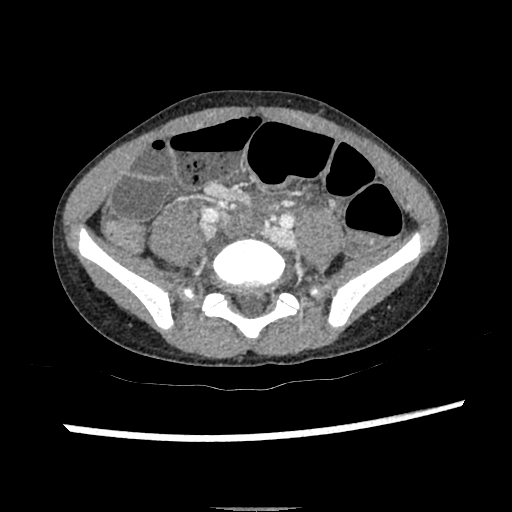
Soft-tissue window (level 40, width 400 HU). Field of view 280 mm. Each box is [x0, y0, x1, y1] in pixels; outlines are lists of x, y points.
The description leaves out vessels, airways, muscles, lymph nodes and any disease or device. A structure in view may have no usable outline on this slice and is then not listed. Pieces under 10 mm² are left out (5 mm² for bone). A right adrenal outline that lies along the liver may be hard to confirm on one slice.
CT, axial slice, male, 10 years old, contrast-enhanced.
Anatomy:
| Structure | Location |
|---|---|
| Small bowel | outline 244,115 262,119 242,150 248,180 229,187 220,180 209,181 199,190 169,199 150,220 109,217 100,229 106,200 130,163 148,143 156,138; outline 299,180 306,182 306,184 298,191 290,191 289,196 282,199 279,205 283,208 291,208 295,204 292,198 303,196 310,188 319,185 323,188 326,196 323,208 304,211 292,210 280,215 269,215 264,219 262,228 251,235 227,237 224,234 223,229 232,218 228,212 234,210 238,203 247,207 251,205 251,197 242,189 243,187 255,184 268,192 276,192 286,189; [334, 198, 343, 213] |
| Large bowel | [104, 219, 146, 254]; outline 269,119 343,140 356,148 397,200 403,215 403,233 374,253 350,256 344,252 346,232 342,217 345,201 330,196 321,178 313,181 296,179 282,189 262,187 246,167 244,150 257,128 |
| Bone | outline 82,228 114,261 167,293 173,322 168,328 160,327 155,322 147,308 131,290 101,266 80,253 79,233; outline 212,293 221,294 227,302 226,306 232,312 248,319 258,318 272,312 275,309 280,294 282,293 291,294 297,300 299,307 294,314 278,318 266,324 258,332 256,337 248,337 229,320 205,314 202,309 203,302 206,296; outline 250,239 267,244 281,256 284,267 280,275 266,284 253,283 247,285 245,282 233,284 222,279 214,269 213,263 215,258 230,244; outline 416,234 418,234 420,238 420,251 417,256 374,285 354,306 346,321 342,325 333,326 328,318 332,301 337,291 350,280 391,257 |
| Body surface (skin) | outline 220,90 283,91 324,102 382,139 428,182 445,215 447,253 435,291 403,328 379,343 335,357 290,365 208,367 166,361 126,349 98,332 78,312 60,281 53,251 54,219 65,189 102,150 148,118 185,98 |